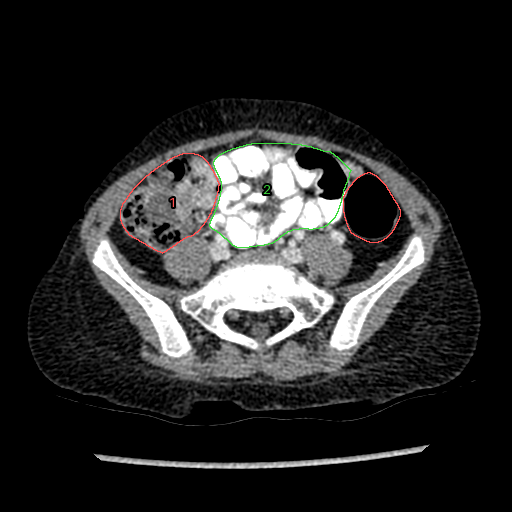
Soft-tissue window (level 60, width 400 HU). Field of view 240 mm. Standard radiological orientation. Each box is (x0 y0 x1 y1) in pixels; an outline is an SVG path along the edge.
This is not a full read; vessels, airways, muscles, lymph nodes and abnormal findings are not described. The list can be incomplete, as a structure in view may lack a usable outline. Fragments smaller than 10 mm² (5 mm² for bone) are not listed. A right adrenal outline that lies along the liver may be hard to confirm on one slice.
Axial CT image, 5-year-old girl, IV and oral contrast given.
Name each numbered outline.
1: large intestine
2: small intestine
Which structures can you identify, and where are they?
| Label | Position |
|---|---|
| Large intestine | outline M182 153L198 154L208 162L219 183L218 191L211 213L200 229L162 253L128 234L120 220V209L132 189L146 175Z; outline M367 172L376 175L386 185L400 209L399 219L392 232L378 242H369L351 233L343 212V196L346 190L357 177Z; about 21.4 cm² on this slice |
| Small intestine | outline M251 143L301 144L330 151L337 156L351 170L335 217L323 227L293 229L272 243L249 247H236L212 229L209 223L221 190L213 161L227 150Z; about 25.0 cm² on this slice |
| Skeleton | outline M102 240L109 244L113 255L127 275L144 291L161 300L171 310L190 346L184 354L171 356L162 350L158 332L142 305L121 284L93 262L94 254Z; outline M252 263L274 264L289 269L323 290L333 301L310 326L294 330L270 345L267 340L284 330L294 319V313L287 306L258 311L226 310L222 316L223 323L232 332L254 340L256 348L220 337L182 308L183 298L202 289L221 272Z; outline M415 237L421 241L423 261L400 276L376 299L365 315L355 344L342 349L333 347L330 342L346 304L354 296L376 284L387 275L400 261L412 239Z |
| Outer skin contour | outline M227 97L295 100L333 112L370 132L430 187L455 231L480 305V329L475 349L456 377L437 387L376 405L264 412L227 403H210L188 415L170 417L72 392L44 375L28 342V310L39 281L88 198L111 168L160 122L190 106Z |